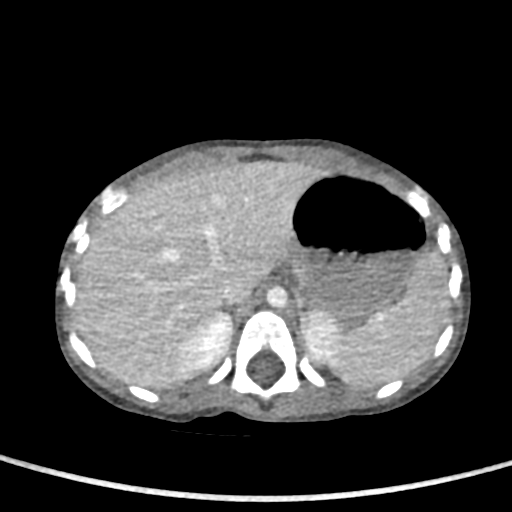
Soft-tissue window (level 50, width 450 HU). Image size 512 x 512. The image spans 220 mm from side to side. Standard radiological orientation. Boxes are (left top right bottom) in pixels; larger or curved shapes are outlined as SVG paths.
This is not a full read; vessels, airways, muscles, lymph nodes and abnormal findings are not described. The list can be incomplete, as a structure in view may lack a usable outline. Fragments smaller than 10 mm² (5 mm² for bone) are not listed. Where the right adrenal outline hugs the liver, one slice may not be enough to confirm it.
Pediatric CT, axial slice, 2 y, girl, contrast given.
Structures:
The spinal canal is at (247 351 284 385). The liver is at outline M252 162L300 164L328 170L329 173L315 176L297 192L289 215L287 250L257 286L243 298L233 293L225 294L221 307L204 312L177 340L171 360L174 380L171 387H145L114 376L92 355L80 334L77 321V270L97 227L147 186L192 172Z. The spleen is at outline M433 251L441 252L445 259L449 307L445 326L432 355L403 375L379 385L355 386L342 381L331 371L329 364L337 356L343 337L353 330L383 321L386 312L405 296L416 262Z. Stomach at outline M332 172L366 178L390 188L420 214L428 238L427 249L413 263L402 295L390 305L371 313L361 325L346 331L327 309L308 306L290 260L291 222L296 200L309 183Z. Left adrenal gland: (291 288 303 314). Right kidney at outline M216 310L225 312L232 323V337L226 353L218 363L203 373L184 381H177L173 373L176 346L201 318Z. Left kidney: (300 310 340 364). The bones are at (60 268 75 306); (70 333 95 367); (73 221 89 253); (102 188 127 214); (130 386 158 402); (209 357 231 383); outline M262 311H269L283 320L295 349V371L299 382L295 390L274 393L267 398L257 393L239 392L232 388L236 372V351L242 332L247 321Z with a hole M265 347L274 351L285 366L283 375L267 389L257 385L246 372L249 360Z; (299 356 324 386); (377 380 401 397); (408 189 429 216); (434 326 452 355); (438 224 450 253); (448 264 461 297). Skin surface: outline M294 138L332 140L383 160L423 187L453 223L467 259L470 310L462 345L448 370L421 395L395 409L308 423H272L230 415L188 422L163 421L122 409L95 393L66 360L58 340L54 315L60 255L85 207L121 174L184 144L209 139Z.